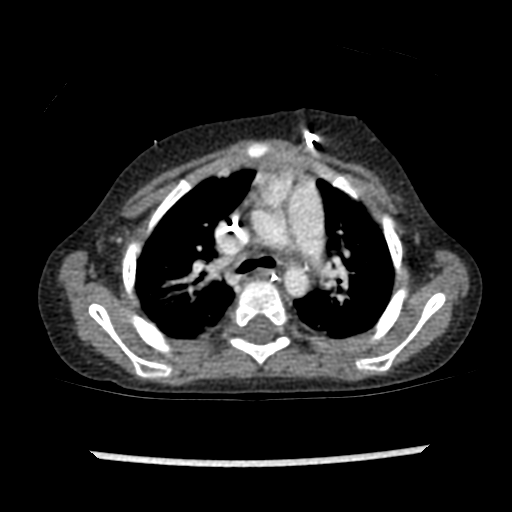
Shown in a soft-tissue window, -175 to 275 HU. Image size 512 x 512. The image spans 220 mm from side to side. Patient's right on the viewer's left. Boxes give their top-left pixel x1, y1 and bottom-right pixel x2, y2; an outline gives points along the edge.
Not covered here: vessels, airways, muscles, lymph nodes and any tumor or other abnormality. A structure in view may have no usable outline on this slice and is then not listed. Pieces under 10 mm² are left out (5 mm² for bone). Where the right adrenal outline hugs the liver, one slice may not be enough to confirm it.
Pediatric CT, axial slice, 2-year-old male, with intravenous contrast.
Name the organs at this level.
Right lung, spinal canal, esophagus and left lung.
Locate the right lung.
Outline [241, 171, 251, 173, 249, 187, 239, 203, 211, 228, 211, 255, 197, 257, 183, 276, 168, 282, 182, 285, 180, 291, 192, 301, 212, 285, 224, 284, 232, 292, 231, 301, 214, 323, 205, 325, 194, 336, 169, 335, 144, 309, 136, 287, 138, 261, 144, 247, 166, 213, 201, 182, 209, 178, 226, 179]; 18.0 cm².
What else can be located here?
- Spinal canal: x1=246 y1=316 x2=272 y2=342
- Esophagus: x1=263 y1=270 x2=282 y2=287
- Left lung: outline [328, 189, 340, 192, 379, 231, 387, 247, 392, 271, 391, 288, 381, 312, 366, 329, 346, 335, 331, 331, 319, 322, 305, 321, 296, 306, 298, 300, 310, 295, 326, 298, 333, 310, 335, 303, 341, 308, 352, 300, 350, 278, 357, 273, 345, 263, 352, 257, 352, 251, 346, 245, 342, 221, 338, 220, 338, 226, 332, 232, 326, 227, 324, 192]; 11.8 cm²
- Bones: outline [93, 303, 98, 304, 104, 308, 115, 333, 121, 342, 134, 355, 149, 362, 155, 362, 165, 365, 170, 368, 169, 373, 167, 375, 148, 376, 138, 374, 136, 372, 134, 363, 129, 356, 108, 332, 90, 315, 89, 307]; x1=123 y1=244 x2=138 y2=292; outline [134, 316, 137, 316, 151, 324, 161, 334, 164, 342, 169, 349, 167, 351, 162, 351, 147, 343, 139, 334, 132, 321, 132, 318]; outline [182, 180, 189, 184, 189, 189, 183, 193, 150, 228, 149, 224, 153, 215, 166, 197]; outline [281, 337, 287, 338, 289, 341, 288, 344, 268, 355, 260, 363, 249, 353, 235, 347, 230, 341, 233, 339, 240, 339, 255, 345, 265, 345, 273, 343]; x1=236 y1=283 x2=285 y2=326; x1=247 y1=144 x2=266 y2=157; x1=333 y1=176 x2=356 y2=197; outline [436, 293, 442, 293, 444, 295, 445, 299, 442, 305, 423, 323, 415, 335, 394, 356, 388, 368, 380, 370, 358, 367, 356, 362, 363, 359, 377, 358, 385, 355, 400, 345, 415, 328, 422, 315, 425, 305, 428, 300]; outline [402, 289, 405, 292, 405, 295, 402, 300, 398, 316, 393, 324, 381, 337, 374, 339, 373, 337, 377, 331, 377, 325, 382, 315, 394, 295, 399, 290]; x1=383 y1=217 x2=401 y2=269
- Skin surface: outline [291, 109, 339, 113, 366, 124, 395, 156, 429, 213, 473, 259, 480, 276, 481, 298, 473, 324, 455, 353, 438, 369, 418, 379, 374, 389, 315, 393, 152, 393, 90, 379, 73, 370, 54, 348, 39, 309, 41, 275, 55, 248, 89, 216, 121, 172, 159, 140, 209, 122]